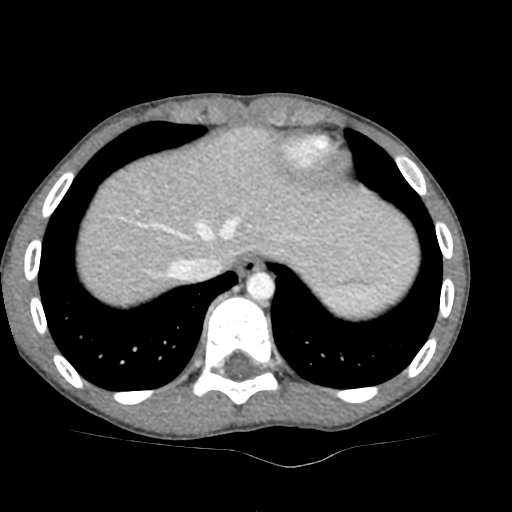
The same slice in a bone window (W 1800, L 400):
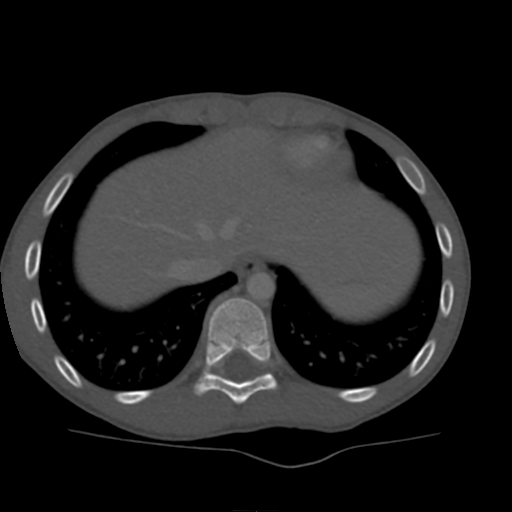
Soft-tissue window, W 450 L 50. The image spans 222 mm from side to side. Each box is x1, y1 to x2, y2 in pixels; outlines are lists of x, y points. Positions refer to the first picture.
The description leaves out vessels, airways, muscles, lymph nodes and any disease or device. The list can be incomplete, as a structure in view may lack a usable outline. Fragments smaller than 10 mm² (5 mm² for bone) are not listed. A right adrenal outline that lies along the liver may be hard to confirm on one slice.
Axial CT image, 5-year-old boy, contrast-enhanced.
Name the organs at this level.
Spinal canal, right lung, left lung, heart, esophagus, liver and spleen.
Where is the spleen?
Outline [345, 283, 383, 285, 400, 290, 402, 293, 392, 304, 373, 315, 349, 319, 331, 311, 312, 289, 313, 287, 334, 286].
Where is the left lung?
Outline [347, 129, 366, 136, 387, 153, 427, 210, 441, 253, 441, 287, 433, 326, 413, 358, 385, 381, 340, 388, 320, 385, 300, 376, 279, 351, 274, 341, 270, 313, 276, 291, 276, 274, 268, 264, 281, 264, 288, 268, 334, 318, 359, 323, 379, 318, 398, 306, 412, 289, 423, 259, 418, 233, 409, 217, 358, 178, 353, 154, 344, 136].
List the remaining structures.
Spinal canal: outline [233, 353, 243, 354, 247, 358, 251, 366, 250, 374, 241, 381, 235, 381, 231, 379, 226, 372, 226, 362]
Right lung: outline [155, 121, 199, 125, 206, 131, 181, 145, 133, 159, 98, 184, 77, 227, 73, 264, 78, 282, 98, 302, 117, 310, 136, 308, 174, 288, 205, 282, 226, 272, 234, 273, 237, 282, 211, 300, 193, 353, 170, 381, 152, 389, 114, 391, 100, 387, 81, 375, 52, 337, 38, 285, 42, 241, 51, 216, 90, 159, 125, 131]
Heart: outline [298, 129, 326, 130, 335, 134, 344, 143, 349, 153, 350, 167, 346, 175, 334, 181, 310, 184, 285, 174, 277, 162, 276, 143, 285, 132]
Esophagus: x1=236 y1=259 x2=261 y2=277
Liver: outline [245, 126, 264, 126, 273, 131, 276, 165, 290, 180, 307, 186, 337, 182, 354, 184, 405, 219, 415, 236, 419, 258, 415, 274, 404, 290, 384, 283, 353, 280, 311, 285, 284, 261, 253, 252, 243, 253, 225, 265, 210, 257, 182, 260, 175, 269, 177, 283, 130, 304, 110, 303, 88, 288, 79, 269, 79, 241, 90, 207, 103, 185, 114, 174, 135, 162, 193, 148, 222, 132]
Skeleton: x1=24 y1=240 x2=40 y2=279; x1=30 y1=298 x2=46 y2=333; outline [68, 172, 70, 172, 73, 175, 69, 186, 54, 209, 48, 215, 44, 216, 42, 209, 47, 195, 55, 183, 65, 173]; x1=54 y1=355 x2=82 y2=387; x1=114 y1=391 x2=151 y2=404; outline [235, 298, 251, 302, 261, 310, 266, 319, 271, 345, 269, 359, 259, 362, 247, 352, 236, 348, 222, 359, 219, 366, 212, 366, 209, 370, 235, 382, 270, 373, 277, 384, 275, 389, 253, 393, 242, 403, 234, 402, 219, 390, 208, 390, 201, 395, 194, 392, 194, 385, 206, 365, 209, 318, 224, 300]; x1=337 y1=387 x2=376 y2=402; outline [398, 157, 407, 158, 414, 163, 418, 168, 425, 182, 425, 193, 420, 194, 407, 181, 396, 161]; x1=408 y1=339 x2=435 y2=376; x1=436 y1=223 x2=452 y2=258; x1=440 y1=279 x2=454 y2=317
Outer skin contour: outline [198, 93, 292, 93, 332, 103, 397, 139, 438, 184, 457, 218, 465, 241, 469, 264, 468, 295, 463, 318, 448, 355, 434, 375, 408, 398, 367, 421, 342, 430, 270, 427, 196, 440, 157, 439, 126, 431, 83, 409, 47, 382, 25, 359, 1, 304, 0, 272, 1, 245, 23, 207, 60, 161, 108, 118, 149, 102]